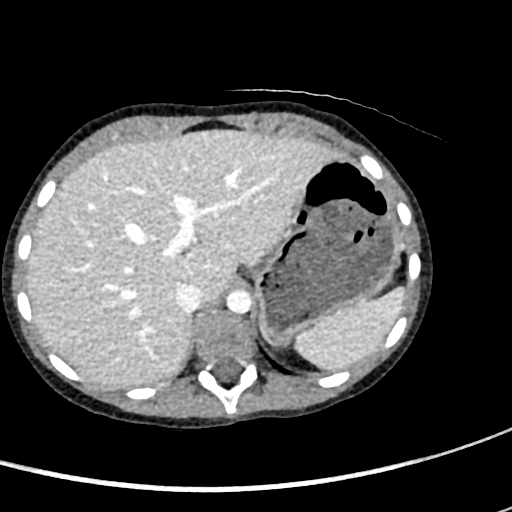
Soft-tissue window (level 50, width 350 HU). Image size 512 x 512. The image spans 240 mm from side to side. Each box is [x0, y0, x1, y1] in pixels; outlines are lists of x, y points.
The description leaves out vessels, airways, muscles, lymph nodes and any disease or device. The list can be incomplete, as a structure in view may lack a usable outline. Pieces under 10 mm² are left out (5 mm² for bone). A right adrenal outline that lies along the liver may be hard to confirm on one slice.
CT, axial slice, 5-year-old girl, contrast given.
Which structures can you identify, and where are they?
Spinal canal: [213, 357, 241, 382]
Liver: outline 212,131 307,141 333,148 344,156 323,163 309,174 276,243 259,259 241,263 215,302 206,303 202,290 192,284 184,284 174,292 175,303 190,317 191,337 185,359 173,375 155,383 132,387 93,381 49,346 30,304 27,272 40,217 66,179 93,156 118,146
Spleen: outline 401,286 405,290 404,298 393,325 382,341 358,362 341,369 324,369 308,361 294,347 296,337 310,327
Stomach: outline 344,159 354,161 365,170 391,204 398,240 393,271 375,294 322,317 283,345 272,338 264,324 256,283 294,229 294,212 308,178 322,166
Left adrenal gland: outline 259,315 261,315 262,324 267,335 272,341 278,344 277,346 270,345 263,338 258,323
Bones: [17, 292, 31, 320]; [18, 235, 31, 259]; [37, 181, 55, 206]; [50, 355, 78, 379]; [127, 387, 155, 399]; outline 249,365 252,365 255,368 256,377 239,394 235,404 235,411 232,413 226,411 223,402 211,390 205,387 198,378 202,371 206,371 213,377 215,382 221,388 229,391 240,383 240,378; [319, 372, 348, 387]; [361, 156, 382, 178]; [385, 318, 405, 347]; [397, 203, 410, 224]; [409, 254, 420, 278]
Skin surface: outline 259,98 296,100 340,116 377,147 412,191 427,228 432,280 425,313 411,343 396,364 372,386 347,400 300,417 261,419 202,431 173,431 104,417 67,400 37,373 1,312 1,245 37,175 76,130 113,110 144,103 218,104